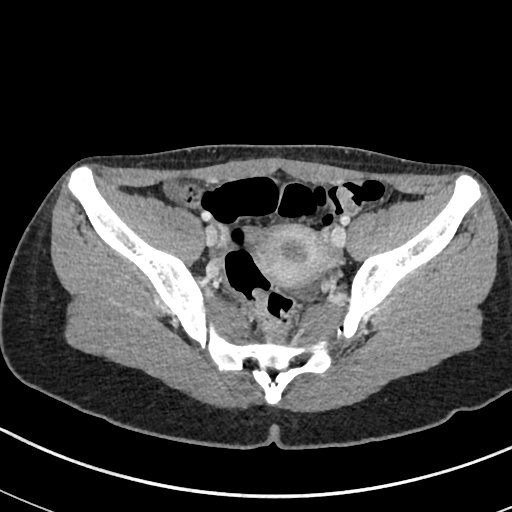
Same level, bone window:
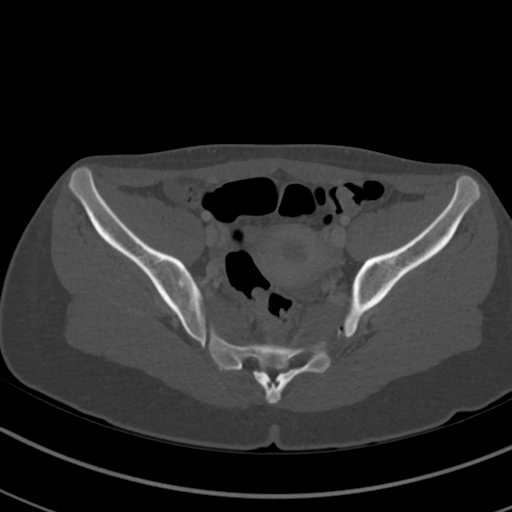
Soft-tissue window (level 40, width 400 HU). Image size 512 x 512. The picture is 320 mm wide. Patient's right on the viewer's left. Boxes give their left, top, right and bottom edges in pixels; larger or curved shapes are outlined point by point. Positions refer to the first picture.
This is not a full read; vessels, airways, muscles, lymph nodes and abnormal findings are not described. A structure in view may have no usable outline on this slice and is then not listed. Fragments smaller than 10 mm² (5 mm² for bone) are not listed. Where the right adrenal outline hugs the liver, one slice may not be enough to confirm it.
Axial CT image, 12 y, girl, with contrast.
Anatomy:
- Large intestine: outline (253, 176) (321, 185) (377, 179) (387, 185) (384, 197) (366, 204) (356, 214) (338, 216) (328, 227) (319, 222) (320, 215) (329, 210) (327, 204) (305, 217) (282, 218) (271, 214) (240, 221) (245, 244) (255, 263) (298, 304) (295, 324) (282, 342) (264, 340) (251, 313) (227, 288) (222, 270) (221, 234) (214, 217) (198, 205) (195, 209) (188, 209) (180, 200) (180, 189) (187, 182) (194, 182) (205, 191) (220, 182)
- Uterus and cervix: outline (281, 224) (304, 226) (318, 234) (327, 245) (328, 267) (319, 278) (308, 285) (297, 288) (284, 287) (274, 281) (256, 259) (254, 250) (260, 234) (268, 227)
- Bones: outline (82, 167) (91, 171) (100, 195) (138, 237) (153, 248) (181, 260) (190, 273) (202, 297) (206, 330) (203, 347) (184, 329) (142, 270) (104, 241) (95, 230) (81, 202) (68, 186) (72, 173); outline (211, 327) (220, 338) (236, 346) (273, 344) (291, 348) (302, 348) (303, 351) (292, 356) (287, 361) (287, 364) (281, 368) (277, 368) (273, 364) (267, 364) (262, 367) (256, 357) (250, 356) (241, 362) (242, 366) (239, 370) (220, 369) (209, 350); outline (321, 342) (324, 342) (323, 349) (329, 358) (330, 362) (328, 367) (322, 372) (305, 371) (295, 375) (281, 391) (280, 398) (275, 403) (269, 403) (265, 397) (265, 390) (256, 380) (253, 372) (255, 370) (263, 370) (270, 379) (268, 385) (270, 386) (273, 383) (276, 386) (278, 384) (276, 381) (276, 377) (281, 372) (300, 368) (305, 365) (314, 354) (313, 347); outline (462, 175) (469, 176) (477, 183) (480, 196) (463, 215) (451, 239) (434, 256) (401, 278) (378, 304) (360, 318) (354, 333) (346, 337) (344, 320) (350, 307) (352, 284) (363, 263) (373, 255) (403, 245) (425, 228) (447, 205) (453, 195) (456, 180)
- Skin surface: outline (211, 144) (347, 146) (408, 160) (460, 165) (476, 172) (511, 218) (510, 393) (479, 409) (455, 415) (429, 431) (392, 441) (347, 448) (260, 447) (246, 451) (221, 451) (169, 443) (134, 433) (56, 401) (22, 382) (1, 359) (1, 282) (22, 234) (55, 183) (71, 166) (85, 158) (149, 154)